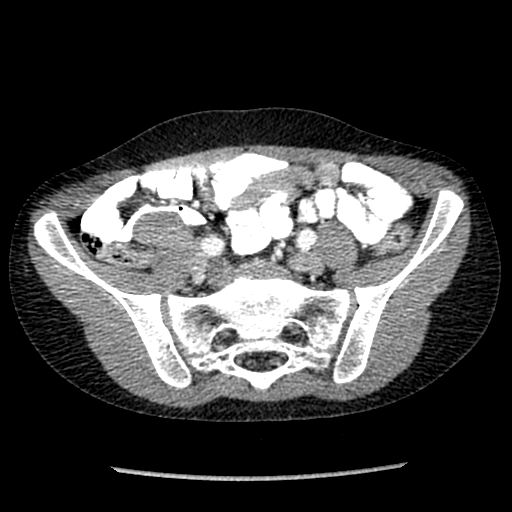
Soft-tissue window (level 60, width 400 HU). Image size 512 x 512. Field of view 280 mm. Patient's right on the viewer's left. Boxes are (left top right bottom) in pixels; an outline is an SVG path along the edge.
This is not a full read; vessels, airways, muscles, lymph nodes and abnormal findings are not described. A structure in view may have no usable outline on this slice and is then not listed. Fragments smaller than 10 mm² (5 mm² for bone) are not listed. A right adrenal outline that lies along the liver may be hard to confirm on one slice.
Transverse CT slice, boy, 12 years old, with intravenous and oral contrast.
On this slice:
| Structure | Location |
|---|---|
| Small intestine | outline M247 153L270 156L291 165L333 164L340 168L347 162H357L396 179L413 195V203L370 246L362 243L337 217L328 216L313 224L299 223L287 235L272 239L261 250L242 255L232 249L224 213L212 209L199 198L192 206L205 221L172 231L151 246L133 241L106 240L80 225L88 208L109 188L126 178L159 169L208 166Z; (206 256 232 285); 64.3 cm² |
| Large intestine | outline M83 231L94 235L105 243H118L133 250L146 252L150 256V264L147 267L135 269L96 259L92 257L81 244L80 234Z; (376 223 413 255); 6.6 cm² |
| Bones | outline M50 212L56 214L79 258L100 279L126 293H158L161 296L162 321L175 348L185 360L188 349L171 325L167 303L169 294L189 298L208 296L240 276H250L263 282L287 280L312 292L346 290L350 302L340 333L335 342L324 350L330 356L328 364L323 369L305 366L284 373L261 389L243 377L226 374L217 368L198 369L188 361L189 383L184 387L170 385L158 375L134 323L123 306L119 302L114 303L117 301L114 296L60 263L40 245L34 226Z with a hole M295 322L310 337L307 343L294 346L280 341L275 343L271 339L284 325Z with a hole M224 327L235 328L241 342L213 353L208 342L216 331Z with a hole M259 349L284 351L289 359L275 370L262 373L245 370L233 362L237 353Z; outline M441 190H449L460 198L463 203L461 211L446 236L404 278L407 281L402 280V285L390 294L380 314L361 373L350 381L336 382L335 364L355 311L359 307L354 288L385 283L410 262L426 234Z |
| Skin surface | outline M261 107L301 108L327 114L363 130L443 154L470 174L489 212L500 260L497 301L480 339L442 376L404 399L361 413L309 421L209 423L162 419L110 405L66 381L31 344L18 319L10 292V243L16 219L26 200L51 177L95 158L170 118L204 110Z |